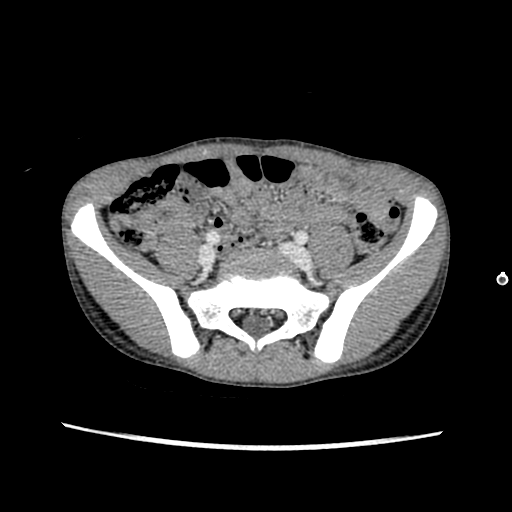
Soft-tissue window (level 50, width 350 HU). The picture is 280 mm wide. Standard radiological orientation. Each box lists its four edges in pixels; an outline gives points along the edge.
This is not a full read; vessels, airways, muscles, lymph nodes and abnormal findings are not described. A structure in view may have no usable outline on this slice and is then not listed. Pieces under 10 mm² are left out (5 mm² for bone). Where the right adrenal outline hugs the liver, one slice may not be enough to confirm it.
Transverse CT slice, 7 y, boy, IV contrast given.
On this slice:
Small intestine: outline (238, 154) (287, 158) (328, 168) (377, 186) (387, 192) (399, 207) (397, 227) (389, 231) (366, 210) (355, 209) (345, 223) (303, 227) (281, 239) (265, 237) (253, 245) (218, 255) (215, 247) (220, 234) (205, 225) (152, 235) (132, 223) (112, 224) (106, 218) (110, 200) (156, 166)
Large intestine: outline (117, 224) (130, 225) (143, 231) (152, 240) (153, 243) (151, 247) (145, 249) (134, 249) (121, 243) (116, 238) (113, 231) (115, 225); outline (357, 211) (361, 211) (368, 214) (386, 232) (386, 241) (379, 249) (364, 254) (359, 254) (356, 251) (352, 232) (351, 217) (354, 212)
Skeleton: outline (88, 204) (93, 206) (98, 229) (113, 254) (138, 275) (154, 283) (167, 286) (174, 291) (179, 306) (189, 320) (191, 330) (199, 345) (195, 353) (187, 357) (176, 355) (172, 351) (164, 319) (152, 297) (108, 259) (74, 234) (71, 228) (74, 217) (82, 207); outline (237, 276) (254, 281) (288, 277) (311, 292) (325, 295) (328, 304) (310, 329) (289, 338) (265, 343) (260, 349) (256, 344) (251, 349) (245, 341) (221, 329) (203, 327) (188, 302) (192, 293) (215, 288) (223, 281) (230, 282) with a hole (233, 307) (281, 308) (287, 313) (288, 319) (278, 330) (264, 336) (256, 344) (228, 317) (227, 313); outline (417, 197) (426, 199) (435, 208) (437, 215) (433, 227) (413, 252) (390, 269) (359, 303) (347, 327) (340, 356) (332, 362) (322, 361) (315, 354) (316, 344) (323, 325) (332, 314) (338, 298) (350, 286) (360, 285) (377, 275) (396, 256) (407, 237)
Outer skin contour: outline (215, 137) (310, 142) (355, 156) (400, 164) (433, 183) (443, 199) (449, 221) (447, 276) (431, 321) (408, 351) (388, 365) (360, 375) (289, 388) (249, 388) (216, 384) (138, 361) (116, 349) (98, 333) (76, 299) (64, 258) (61, 215) (70, 189) (90, 171) (111, 162) (159, 154) (196, 140)